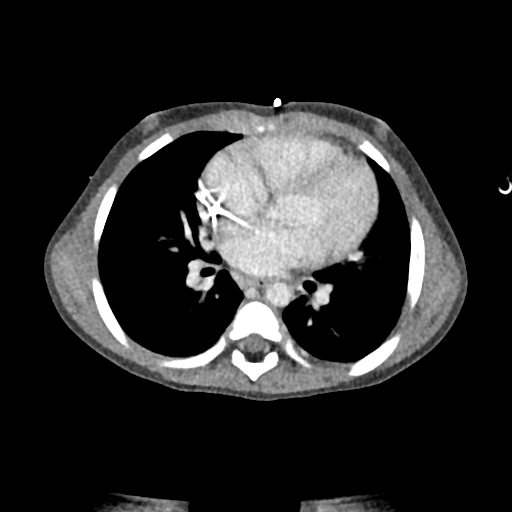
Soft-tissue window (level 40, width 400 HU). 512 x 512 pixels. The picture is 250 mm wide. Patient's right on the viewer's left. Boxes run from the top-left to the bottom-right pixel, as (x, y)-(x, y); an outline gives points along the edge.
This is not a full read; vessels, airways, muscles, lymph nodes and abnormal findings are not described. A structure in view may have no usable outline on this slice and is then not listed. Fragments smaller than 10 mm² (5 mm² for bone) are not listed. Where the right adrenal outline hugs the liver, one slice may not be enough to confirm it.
Pediatric CT, axial slice, male aged 3, with contrast.
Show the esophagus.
At (246, 276)-(269, 289).
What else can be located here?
- Right lung: outline (198, 130) (227, 131) (239, 135) (206, 164) (197, 181) (195, 197) (203, 226) (202, 245) (218, 254) (221, 265) (242, 291) (243, 299) (214, 344) (194, 355) (174, 357) (146, 349) (123, 330) (104, 292) (97, 255) (110, 208) (127, 174) (139, 162) (176, 138) with a hole (194, 259) (199, 259) (203, 267) (199, 281) (190, 284) (187, 280) (188, 264); 51.3 cm²
- Heart: outline (267, 133) (297, 133) (332, 140) (357, 153) (370, 167) (377, 189) (378, 212) (361, 243) (346, 257) (296, 277) (267, 277) (233, 269) (214, 245) (198, 210) (197, 191) (202, 174) (208, 162) (222, 149); 50.2 cm²
- Spinal canal: (243, 333)-(264, 352)
- Left lung: outline (375, 165) (391, 179) (407, 221) (409, 259) (405, 292) (395, 323) (378, 345) (356, 359) (330, 359) (300, 344) (284, 320) (284, 311) (301, 300) (307, 311) (304, 326) (312, 327) (314, 316) (332, 301) (335, 287) (332, 281) (321, 281) (316, 274) (340, 266) (350, 266) (361, 272) (373, 257) (366, 249) (378, 226) (382, 201); 24.5 cm²
- Bones: outline (95, 281) (100, 285) (109, 308) (121, 329) (125, 340) (124, 342) (118, 340) (114, 336) (100, 315) (96, 305) (93, 291) (93, 282); outline (111, 188) (113, 188) (115, 191) (113, 200) (107, 213) (101, 232) (99, 236) (96, 237) (94, 235) (96, 217) (104, 196); (141, 135)-(170, 157); outline (222, 340) (224, 342) (222, 349) (213, 358) (202, 365) (194, 367) (173, 367) (167, 364) (174, 360) (184, 360) (203, 354); (230, 302)-(280, 340); outline (235, 351) (241, 353) (245, 360) (251, 363) (261, 362) (270, 353) (274, 353) (277, 356) (277, 360) (271, 368) (253, 379) (235, 365) (232, 361) (232, 355); (286, 344)-(298, 358); outline (393, 338) (397, 339) (397, 343) (390, 354) (381, 363) (364, 373) (358, 375) (352, 374) (351, 371) (355, 364); (361, 142)-(387, 168); (408, 222)-(424, 301)
- Skin surface: outline (296, 101) (339, 104) (378, 118) (399, 137) (419, 165) (457, 239) (467, 274) (461, 308) (443, 338) (420, 359) (373, 385) (271, 401) (167, 387) (123, 369) (87, 345) (56, 309) (46, 283) (44, 260) (56, 229) (112, 147) (141, 120) (168, 108) (200, 102) (279, 106)